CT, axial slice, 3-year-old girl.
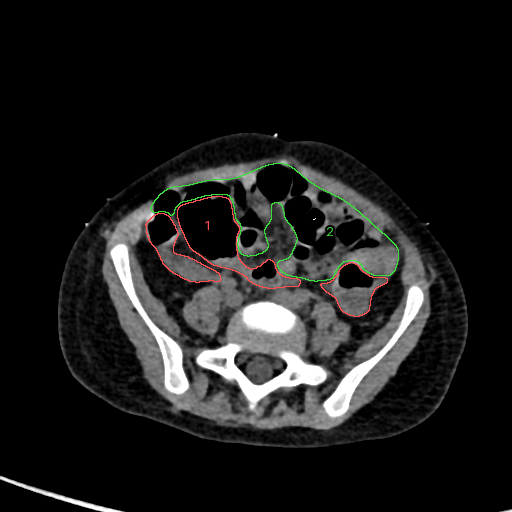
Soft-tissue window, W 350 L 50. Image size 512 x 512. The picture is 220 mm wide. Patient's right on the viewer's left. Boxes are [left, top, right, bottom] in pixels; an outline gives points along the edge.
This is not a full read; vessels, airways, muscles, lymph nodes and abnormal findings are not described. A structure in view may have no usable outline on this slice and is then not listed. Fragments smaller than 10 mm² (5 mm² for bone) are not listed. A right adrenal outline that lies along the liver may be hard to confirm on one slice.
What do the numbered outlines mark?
1: large intestine
2: small intestine
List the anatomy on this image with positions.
Small intestine: outline 273,163 291,166 366,217 396,245 398,260 395,270 390,275 373,275 357,261 348,260 338,267 332,278 326,280 314,281 285,274 277,262 290,255 297,238 277,202 271,205 271,219 264,230 267,249 249,256 241,254 238,249 241,227 235,218 232,200 226,194 183,201 172,215 164,211 153,212 150,208 167,188 234,178; 24.0 cm². Large intestine at outline 157,213 168,215 175,225 178,235 173,246 173,251 177,254 188,256 215,270 220,275 219,281 189,281 173,273 162,263 156,249 148,239 145,225 146,222; outline 211,196 226,197 231,203 233,218 239,226 236,249 240,260 251,269 270,259 280,274 299,279 298,286 267,288 256,285 234,270 211,264 189,247 178,222 177,209 182,204; outline 349,262 357,264 370,276 387,278 386,283 374,290 371,296 369,310 359,316 353,316 343,312 336,299 320,285 321,283 332,280 339,269; 15.8 cm². Bones at outline 120,244 124,245 127,250 133,291 140,305 151,322 175,342 181,351 181,366 187,381 187,388 181,393 173,392 166,387 164,359 158,341 133,304 118,275 111,251; outline 229,344 235,344 239,347 233,357 233,363 254,385 262,385 285,371 288,363 282,357 284,352 297,356 306,365 318,366 325,373 325,377 315,384 302,382 292,386 278,386 258,399 251,407 252,402 235,378 227,378 213,369 201,365 197,360 202,352 217,350; [243, 302, 295, 332]; outline 414,286 421,291 423,296 415,315 392,346 361,378 351,394 347,409 339,415 331,416 326,411 324,403 334,393 342,380 356,366 375,356 392,338 402,322 406,309 408,293. Skin surface at outline 241,132 324,142 352,154 381,176 409,204 447,253 465,297 466,340 445,396 437,408 414,427 390,437 321,448 219,442 118,409 88,390 70,371 58,334 58,295 67,257 82,229 113,195 157,165 206,140.